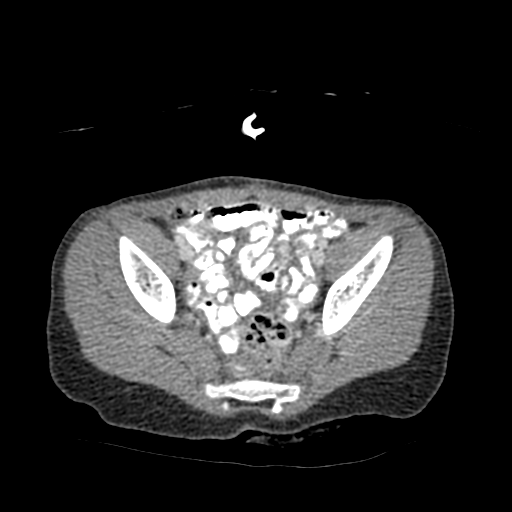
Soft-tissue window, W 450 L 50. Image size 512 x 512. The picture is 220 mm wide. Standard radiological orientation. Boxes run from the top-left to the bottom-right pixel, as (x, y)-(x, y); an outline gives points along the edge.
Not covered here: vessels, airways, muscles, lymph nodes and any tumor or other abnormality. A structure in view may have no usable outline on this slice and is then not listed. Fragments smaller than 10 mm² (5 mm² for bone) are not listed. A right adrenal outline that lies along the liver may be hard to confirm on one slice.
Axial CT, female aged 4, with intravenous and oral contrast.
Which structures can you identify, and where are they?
| Organ or tissue | Where |
|---|---|
| Small intestine | outline (245, 200) (262, 200) (289, 208) (329, 208) (344, 218) (347, 228) (334, 238) (318, 239) (311, 248) (309, 261) (317, 284) (312, 303) (302, 319) (292, 327) (275, 313) (252, 313) (242, 322) (238, 347) (230, 355) (217, 344) (184, 295) (182, 277) (194, 263) (195, 246) (191, 240) (168, 227) (166, 213) (181, 202) (207, 207) |
| Rectum | outline (255, 314) (264, 314) (276, 318) (285, 324) (291, 333) (290, 348) (287, 356) (276, 369) (268, 373) (243, 372) (234, 367) (234, 361) (240, 355) (244, 325) (247, 319) |
| Skeleton | outline (122, 236) (131, 240) (169, 279) (175, 298) (175, 311) (173, 318) (169, 322) (161, 322) (149, 314) (126, 283) (119, 257) (119, 242); outline (243, 380) (257, 380) (274, 384) (296, 385) (299, 387) (299, 392) (296, 399) (281, 402) (279, 404) (281, 409) (278, 412) (272, 411) (272, 408) (276, 402) (275, 397) (250, 400) (239, 399) (227, 395) (211, 397) (206, 393) (207, 384) (217, 387) (234, 384); outline (383, 236) (389, 236) (392, 239) (392, 250) (387, 266) (377, 283) (347, 323) (340, 329) (329, 336) (323, 334) (322, 331) (318, 332) (322, 329) (323, 308) (335, 281) (352, 268) |
| Outer skin contour | outline (220, 176) (262, 178) (337, 194) (391, 200) (407, 206) (427, 223) (445, 256) (454, 319) (443, 379) (424, 407) (403, 417) (351, 417) (315, 437) (285, 445) (269, 445) (243, 438) (183, 439) (122, 428) (106, 421) (60, 389) (49, 367) (46, 328) (52, 265) (59, 244) (71, 225) (85, 212) (121, 198) |